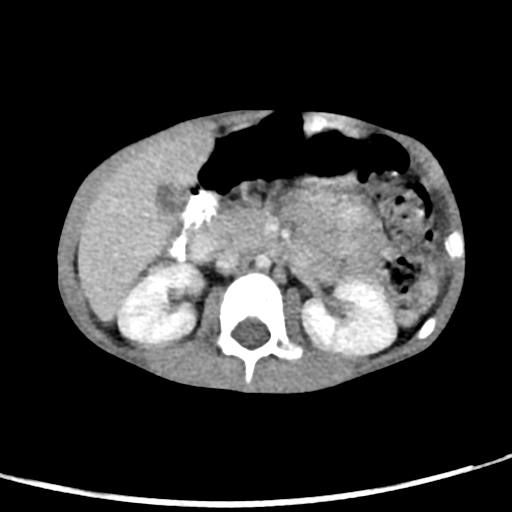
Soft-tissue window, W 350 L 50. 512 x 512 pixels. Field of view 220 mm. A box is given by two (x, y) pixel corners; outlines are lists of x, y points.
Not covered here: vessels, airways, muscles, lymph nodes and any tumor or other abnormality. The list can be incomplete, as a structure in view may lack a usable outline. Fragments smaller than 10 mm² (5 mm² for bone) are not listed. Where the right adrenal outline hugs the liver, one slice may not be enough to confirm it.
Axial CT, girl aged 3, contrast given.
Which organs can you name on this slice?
Spinal canal, liver, gallbladder, spleen, stomach, pancreas, duodenum, small intestine, large intestine, right kidney and left kidney.
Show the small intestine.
Outline (303, 186) (358, 192) (374, 202) (384, 244) (376, 261) (376, 280) (353, 276) (329, 285) (306, 272) (315, 257) (314, 249) (305, 240) (293, 236) (295, 226) (290, 221) (269, 209) (269, 203) (275, 196); 14.0 cm².
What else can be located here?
Spinal canal: (233, 321)-(267, 349)
Liver: outline (201, 129) (212, 133) (212, 143) (195, 169) (193, 181) (182, 189) (169, 179) (161, 179) (153, 186) (152, 206) (157, 214) (173, 222) (173, 227) (159, 252) (128, 288) (112, 320) (106, 324) (88, 301) (78, 271) (79, 238) (90, 205) (109, 177) (133, 157) (167, 138); 22.2 cm²
Gallbladder: (153, 181)-(179, 217); 1.5 cm²
Spleen: outline (430, 262) (433, 262) (435, 267) (437, 280) (436, 296) (433, 302) (419, 314) (411, 325) (401, 326) (398, 323) (397, 314) (400, 310) (406, 309) (411, 306) (417, 298) (423, 280) (428, 274) (428, 266); 1.9 cm²
Stomach: (309, 136)-(354, 178); 2.8 cm²
Pancreas: (210, 207)-(273, 249); 3.6 cm²
Duodenum: (187, 228)-(221, 263); (265, 240)-(314, 266); 3.4 cm²
Large intestine: outline (281, 109) (294, 109) (302, 114) (306, 138) (313, 133) (326, 136) (307, 167) (307, 173) (315, 179) (347, 178) (354, 168) (357, 144) (368, 137) (391, 136) (408, 152) (412, 165) (431, 194) (436, 245) (417, 294) (407, 307) (399, 308) (393, 303) (380, 277) (378, 261) (386, 243) (380, 230) (376, 202) (360, 190) (291, 181) (244, 185) (227, 194) (210, 221) (191, 234) (184, 260) (160, 258) (176, 225) (182, 194) (194, 183) (196, 172) (211, 151) (216, 135); 34.1 cm²
Right kidney: outline (171, 264) (192, 266) (203, 278) (204, 287) (200, 295) (191, 295) (176, 287) (167, 290) (167, 300) (171, 308) (183, 302) (193, 305) (195, 323) (190, 332) (175, 343) (153, 348) (139, 347) (120, 331) (120, 306) (139, 281) (153, 271); 9.3 cm²
Left kidney: outline (351, 278) (369, 278) (379, 283) (385, 290) (395, 318) (395, 339) (384, 349) (372, 354) (349, 355) (321, 349) (313, 343) (302, 324) (302, 308) (311, 298) (321, 299) (334, 316) (344, 318) (352, 304) (337, 298) (333, 290) (338, 284); 9.8 cm²
Bones: outline (243, 276) (266, 276) (273, 282) (281, 296) (287, 340) (292, 346) (301, 350) (299, 357) (291, 359) (274, 353) (261, 356) (254, 364) (249, 381) (246, 379) (245, 362) (237, 355) (226, 354) (218, 342) (222, 332) (220, 308) (224, 295) (228, 288) with a hole (247, 315) (257, 316) (268, 326) (271, 333) (269, 341) (253, 351) (243, 348) (229, 335) (232, 328); (419, 319)-(434, 337); (446, 233)-(462, 256)
Skin surface: outline (245, 107) (289, 108) (308, 114) (332, 112) (351, 116) (365, 121) (382, 134) (423, 145) (438, 160) (461, 213) (466, 241) (466, 271) (459, 300) (449, 321) (423, 350) (326, 389) (296, 394) (254, 394) (193, 387) (158, 377) (102, 350) (75, 326) (59, 292) (57, 251) (66, 213) (84, 178) (111, 153) (140, 137) (189, 118)